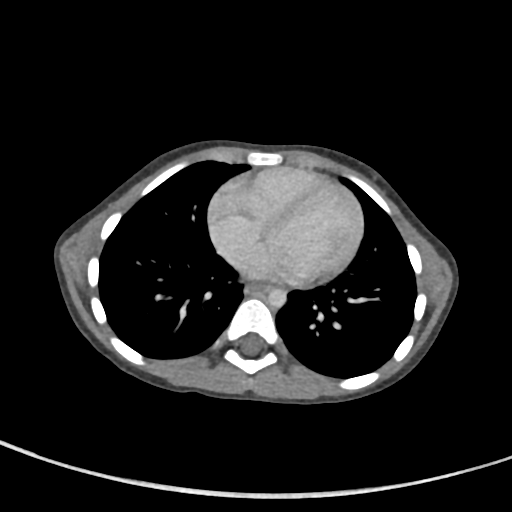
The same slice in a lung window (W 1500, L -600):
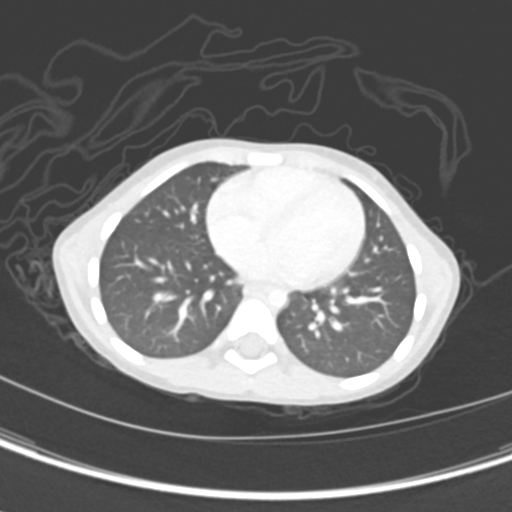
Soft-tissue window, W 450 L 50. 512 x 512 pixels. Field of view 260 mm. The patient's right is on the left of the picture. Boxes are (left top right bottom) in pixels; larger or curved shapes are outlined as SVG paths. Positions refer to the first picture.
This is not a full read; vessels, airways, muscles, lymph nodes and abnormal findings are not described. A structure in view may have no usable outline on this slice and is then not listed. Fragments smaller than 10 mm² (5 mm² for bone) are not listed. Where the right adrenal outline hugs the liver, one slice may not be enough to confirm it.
Pediatric CT, axial slice, 4 y, girl, contrast given.
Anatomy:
- Vertebral canal: (239 335 262 356)
- Right lung: outline M199 162L245 167L217 187L205 208L209 241L215 253L236 274L234 279L226 282L239 284L242 297L229 322L204 349L182 357H149L123 341L108 321L98 285L100 257L106 241L125 214L169 178Z with a hole M195 203L198 207L196 221L193 222L189 217Z with a hole M208 289L214 294L204 303L202 310L201 298Z with a hole M159 291L174 298L156 303L153 296Z with a hole M187 297L191 298L188 315L174 335L171 331L179 318L177 310Z
- Left lung: outline M344 180L362 190L389 217L405 245L415 279L413 318L409 330L388 359L371 371L352 377L327 375L303 363L288 348L276 326V317L288 304L291 292L325 288L343 274H356L350 266L360 251L366 222L360 200Z with a hole M346 295H378L385 303L348 304Z with a hole M313 299L326 317L317 328L320 332L318 338L307 328L315 320L311 309Z with a hole M330 319L342 323V329L335 330L329 323Z
- Heart: outline M269 166H292L326 174L349 189L359 202L363 235L357 250L345 268L325 283L301 289L259 279L248 280L216 252L207 225V211L213 195L231 178L254 168Z
- Esophagus: (245 282 273 294)
- Bone: (88 258 98 286); (91 298 105 323); (101 213 120 239); (111 338 142 364); outline M178 164L184 165L148 192L142 194L143 190L154 179L166 170Z; (215 340 220 345); outline M229 350H233L244 360H259L269 353L273 354L276 360L273 363L253 373H248L233 364L225 357L226 353Z; (228 299 277 343); (249 153 280 164); (341 373 378 389); outline M351 176L361 180L373 189L386 203L389 211L388 212L384 209L358 184L351 179Z; (394 336 413 360); (408 245 421 273); (414 294 426 320)
- Body surface (skin): outline M213 140L318 146L355 158L377 172L447 248L457 269L453 303L427 352L404 376L368 395L329 403L227 399L174 391L147 383L119 368L85 338L66 307L56 275L54 253L61 235L152 160L182 146Z